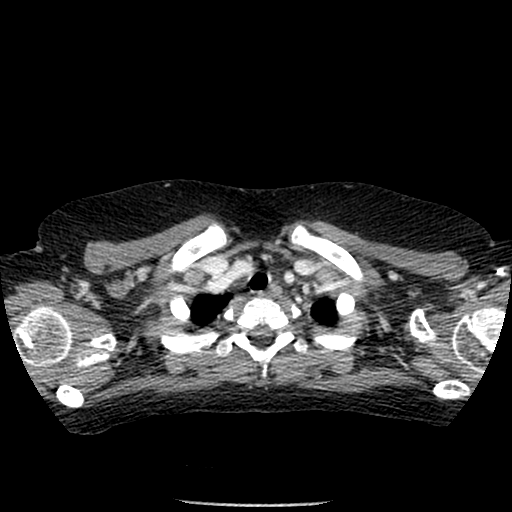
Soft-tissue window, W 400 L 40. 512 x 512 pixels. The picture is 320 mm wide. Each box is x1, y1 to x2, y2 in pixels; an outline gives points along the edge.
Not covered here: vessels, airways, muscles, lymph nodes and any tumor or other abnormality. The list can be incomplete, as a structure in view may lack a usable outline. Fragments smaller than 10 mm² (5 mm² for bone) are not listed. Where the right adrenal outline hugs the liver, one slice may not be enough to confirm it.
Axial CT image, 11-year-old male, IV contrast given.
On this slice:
Spinal canal: x1=250 y1=329 x2=271 y2=343. The right lung is at x1=192 y1=295 x2=227 y2=323. The left lung is at x1=312 y1=300 x2=334 y2=323. Esophagus: x1=263 y1=284 x2=282 y2=298. Skeleton at outline [39, 308, 49, 308, 58, 311, 70, 332, 69, 347, 59, 363, 47, 365, 35, 363, 23, 354, 16, 342, 14, 332, 19, 320]; x1=57 y1=385 x2=82 y2=406; x1=79 y1=354 x2=107 y2=365; x1=91 y1=334 x2=115 y2=349; x1=162 y1=332 x2=216 y2=353; x1=170 y1=298 x2=189 y2=320; outline [211, 226, 218, 226, 223, 231, 225, 235, 224, 243, 192, 261, 183, 270, 174, 268, 174, 256, 177, 251, 186, 242, 202, 234]; outline [285, 332, 291, 333, 293, 338, 267, 360, 255, 359, 248, 351, 234, 342, 231, 345, 229, 352, 225, 355, 219, 354, 216, 350, 220, 341, 234, 334, 243, 333, 249, 343, 254, 348, 264, 351, 276, 341, 277, 337, 281, 333]; x1=225 y1=310 x2=232 y2=319; x1=238 y1=298 x2=287 y2=328; x1=291 y1=307 x2=299 y2=316; outline [299, 226, 302, 227, 310, 236, 328, 240, 344, 249, 357, 264, 359, 269, 359, 276, 356, 278, 350, 275, 315, 250, 294, 242, 292, 239, 292, 235, 295, 229]; x1=295 y1=341 x2=305 y2=353; x1=316 y1=334 x2=352 y2=349; x1=336 y1=294 x2=353 y2=314; x1=410 y1=310 x2=434 y2=341; x1=434 y1=380 x2=468 y2=397; x1=451 y1=308 x2=502 y2=367. Outer skin contour: outline [168, 179, 200, 180, 244, 188, 277, 188, 330, 181, 361, 182, 450, 207, 476, 221, 492, 235, 510, 239, 510, 299, 489, 360, 459, 410, 441, 425, 351, 411, 289, 411, 154, 415, 94, 435, 83, 435, 69, 429, 36, 387, 14, 340, 1, 298, 1, 254, 31, 245, 42, 221, 72, 200].